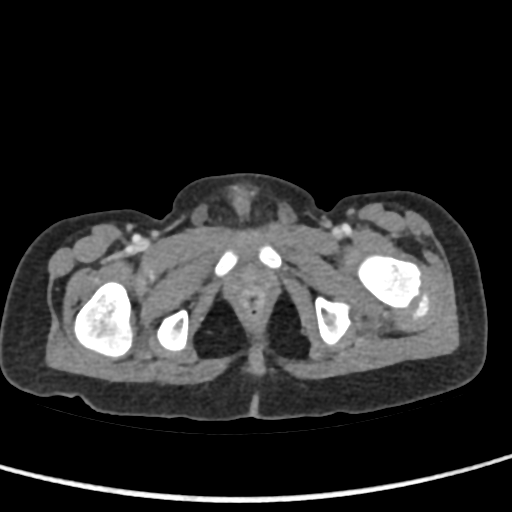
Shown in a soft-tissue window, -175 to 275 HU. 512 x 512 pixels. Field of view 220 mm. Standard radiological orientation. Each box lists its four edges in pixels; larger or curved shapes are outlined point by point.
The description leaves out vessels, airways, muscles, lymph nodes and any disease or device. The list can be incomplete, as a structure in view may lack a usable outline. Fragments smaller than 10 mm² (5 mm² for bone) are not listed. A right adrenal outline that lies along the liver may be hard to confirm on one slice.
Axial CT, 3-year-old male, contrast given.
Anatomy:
[{"structure": "rectum", "location": ["left=239, top=286, right=265, bottom=320"]},
{"structure": "prostate", "location": ["left=243, top=264, right=257, bottom=281"]},
{"structure": "right proximal femur", "location": ["outline (107, 283) (118, 283) (125, 289) (130, 307) (128, 323) (132, 331) (132, 341) (125, 353) (115, 357) (104, 355) (85, 346) (79, 341) (75, 332) (75, 322) (79, 311) (98, 289)"]},
{"structure": "left proximal femur", "location": ["left=358, top=255, right=420, bottom=307", "left=413, top=293, right=428, bottom=318"]},
{"structure": "other bones", "location": ["left=157, top=310, right=187, bottom=350", "left=215, top=251, right=236, bottom=275", "left=259, top=246, right=281, bottom=267", "left=315, top=297, right=350, bottom=344"]},
{"structure": "outer skin contour", "location": ["outline (232, 173) (276, 177) (298, 186) (323, 203) (370, 192) (406, 191) (422, 195) (442, 207) (469, 239) (481, 274) (487, 314) (487, 343) (483, 363) (475, 376) (446, 393) (380, 411) (288, 420) (207, 422) (109, 415) (72, 399) (28, 393) (1, 378) (1, 300) (24, 253) (41, 233) (62, 220) (93, 212) (133, 210) (159, 213) (191, 183)"]}]